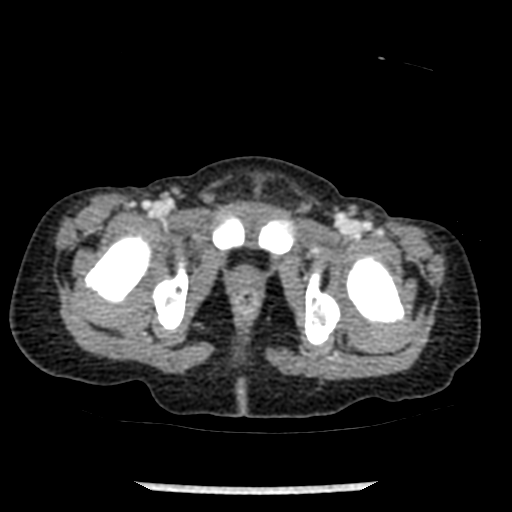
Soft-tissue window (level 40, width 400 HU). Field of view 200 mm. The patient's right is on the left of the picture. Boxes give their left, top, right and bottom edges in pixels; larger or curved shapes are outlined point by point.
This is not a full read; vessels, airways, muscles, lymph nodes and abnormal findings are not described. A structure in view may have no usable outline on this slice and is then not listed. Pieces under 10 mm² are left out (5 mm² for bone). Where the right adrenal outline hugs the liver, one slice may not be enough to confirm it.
CT, axial slice, boy, younger than 2 years, with intravenous and oral contrast.
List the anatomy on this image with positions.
- Rectum: outline (241, 286) (249, 286) (254, 288) (260, 297) (260, 301) (256, 309) (247, 315) (241, 315) (238, 313) (232, 299) (233, 292)
- Prostate: left=231, top=265, right=259, bottom=284
- Right proximal femur: outline (128, 237) (140, 238) (148, 244) (150, 249) (149, 260) (140, 279) (129, 292) (121, 300) (111, 301) (87, 286) (85, 278) (116, 242)
- Left proximal femur: outline (363, 258) (370, 258) (376, 261) (391, 277) (403, 310) (402, 315) (398, 319) (394, 321) (371, 320) (359, 310) (351, 298) (347, 287) (348, 274) (351, 268)
- Other bones: outline (181, 264) (188, 281) (184, 312) (181, 321) (176, 327) (173, 329) (166, 329) (158, 319) (158, 313) (152, 296) (156, 286) (159, 283) (164, 280) (173, 279) (178, 274); outline (230, 218) (235, 218) (240, 222) (244, 230) (244, 239) (240, 245) (221, 249) (215, 245) (213, 241) (213, 233) (227, 219); outline (271, 221) (287, 222) (289, 224) (288, 227) (290, 228) (290, 233) (293, 241) (290, 248) (286, 252) (280, 254) (274, 253) (260, 246) (258, 242) (261, 229); outline (315, 273) (319, 277) (319, 291) (330, 296) (339, 309) (339, 318) (335, 326) (328, 334) (328, 337) (320, 344) (313, 344) (307, 338) (305, 333) (305, 296) (310, 278)
- Skin surface: outline (243, 156) (269, 157) (301, 166) (344, 192) (390, 212) (433, 222) (459, 241) (467, 254) (477, 286) (480, 334) (473, 354) (445, 387) (418, 399) (366, 401) (330, 415) (308, 419) (189, 416) (168, 411) (136, 385) (97, 385) (58, 377) (42, 370) (26, 357) (12, 330) (12, 291) (28, 242) (41, 218) (55, 203) (81, 190) (143, 184)